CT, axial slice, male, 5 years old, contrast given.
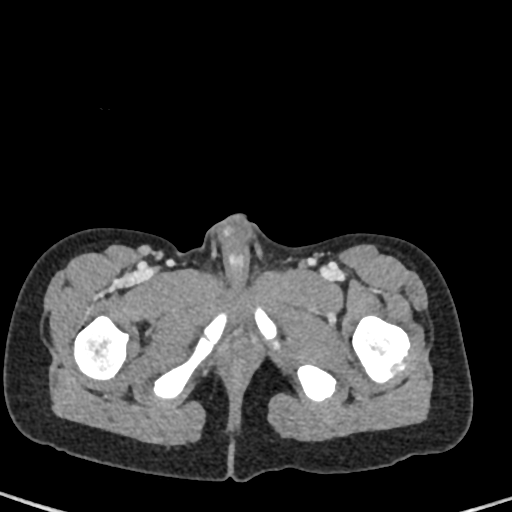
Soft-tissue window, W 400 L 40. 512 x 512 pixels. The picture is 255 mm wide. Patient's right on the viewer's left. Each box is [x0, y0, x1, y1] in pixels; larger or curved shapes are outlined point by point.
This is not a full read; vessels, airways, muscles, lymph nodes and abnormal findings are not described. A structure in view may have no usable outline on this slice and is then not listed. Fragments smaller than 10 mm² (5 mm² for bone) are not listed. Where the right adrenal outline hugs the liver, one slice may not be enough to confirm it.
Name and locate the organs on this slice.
Right proximal femur: outline 99,317 108,319 121,333 127,334 127,339 124,343 123,361 112,376 103,378 92,377 85,373 76,361 74,354 75,342 78,335. Rectum: [231, 352, 245, 373]. Prostate at [235, 336, 247, 347]. Left proximal femur: outline 369,316 400,328 409,343 407,354 402,360 404,369 382,382 374,380 369,375 352,343 359,323 363,318. Other bones: outline 220,314 223,314 226,320 219,338 212,346 211,350 193,369 181,391 174,397 170,398 163,398 157,395 154,391 155,382 164,374 184,364 192,356 200,339 207,336 204,332 205,329; outline 258,308 265,313 275,326 276,333 272,338 267,339 258,327 255,319 255,312; outline 303,365 315,366 329,374 335,380 334,390 329,397 326,397 320,401 316,401 306,395 298,377 298,369. The skin surface is at outline 230,216 245,217 270,237 290,245 310,244 345,234 372,233 399,238 424,252 440,271 453,299 469,365 472,414 461,439 440,453 411,458 372,471 322,475 286,470 243,482 195,483 137,475 85,463 25,437 1,399 1,349 22,284 39,257 61,239 92,228 136,230 177,246 189,247.